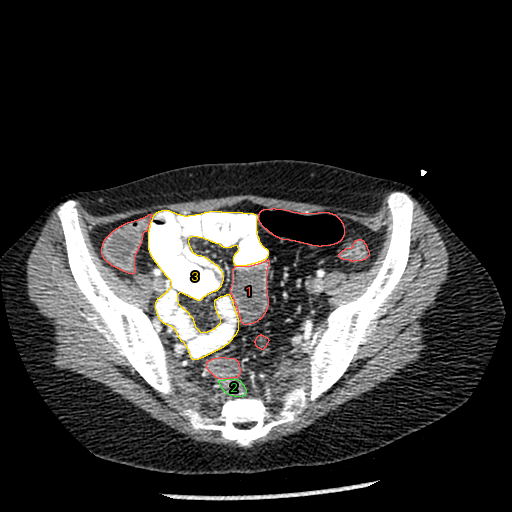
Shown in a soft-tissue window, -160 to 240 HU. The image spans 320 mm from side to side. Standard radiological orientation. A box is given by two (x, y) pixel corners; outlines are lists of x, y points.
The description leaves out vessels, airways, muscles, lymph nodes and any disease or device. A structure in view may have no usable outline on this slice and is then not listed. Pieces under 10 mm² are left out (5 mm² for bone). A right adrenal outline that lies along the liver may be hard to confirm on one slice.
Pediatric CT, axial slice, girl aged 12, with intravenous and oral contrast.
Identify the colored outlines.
1: large intestine
2: rectum
3: small intestine
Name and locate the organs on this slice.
[{"structure": "small intestine", "location": ["outline (161, 210) (185, 216) (209, 211) (253, 213) (256, 215) (259, 241) (268, 250) (267, 257) (261, 261) (235, 265) (236, 245) (223, 247) (202, 237) (189, 238) (192, 251) (217, 265) (223, 280) (217, 290) (200, 300) (180, 292) (178, 303) (201, 332) (213, 329) (220, 322) (214, 306) (214, 300) (220, 296) (230, 295) (238, 318) (238, 330) (232, 339) (198, 359) (190, 357) (175, 330) (159, 319) (155, 309) (157, 298) (171, 285) (148, 249) (150, 222) (153, 215)"]},
{"structure": "large intestine", "location": ["outline (148, 214) (152, 215) (149, 220) (147, 230) (142, 235) (141, 243) (134, 257) (134, 273) (132, 274) (123, 271) (107, 262) (101, 254) (101, 247) (104, 239) (119, 226) (142, 218)", "outline (219, 357) (236, 359) (239, 363) (240, 368) (239, 375) (237, 377) (229, 378) (215, 377) (207, 369) (206, 362) (213, 358)", "outline (268, 259) (269, 264) (266, 271) (267, 309) (263, 316) (257, 321) (243, 324) (230, 293) (232, 269) (235, 266) (250, 266)", "(254, 334)-(269, 349)", "outline (272, 208) (299, 213) (329, 212) (335, 214) (343, 223) (344, 235) (337, 243) (321, 246) (281, 239) (264, 228) (258, 220) (258, 214) (261, 210)", "outline (358, 239) (364, 241) (369, 251) (369, 255) (365, 259) (351, 261) (348, 259) (340, 258) (338, 256) (338, 254) (342, 250) (345, 248) (350, 248) (353, 245) (354, 241)"]},
{"structure": "rectum", "location": ["outline (224, 379) (240, 380) (246, 389) (245, 394) (242, 396) (234, 396) (226, 393) (221, 388) (218, 382) (219, 380)"]},
{"structure": "bones", "location": ["outline (69, 201) (75, 203) (73, 207) (84, 242) (106, 285) (120, 299) (136, 304) (151, 322) (164, 352) (169, 385) (166, 393) (151, 385) (130, 363) (112, 331) (78, 287) (70, 268) (58, 213)", "outline (300, 389) (303, 390) (305, 394) (303, 405) (301, 405) (302, 399) (298, 398) (293, 400) (285, 410) (286, 412) (293, 412) (293, 419) (272, 426) (264, 435) (251, 440) (247, 444) (242, 444) (236, 439) (228, 439) (217, 429) (196, 428) (192, 423) (190, 413) (187, 411) (190, 410) (192, 413) (196, 413) (201, 420) (200, 423) (205, 426) (212, 424) (224, 426) (226, 422) (224, 419) (221, 419) (225, 417) (222, 415) (222, 409) (228, 401) (254, 399) (259, 400) (265, 408) (262, 424) (265, 426) (273, 421) (276, 422) (285, 418) (282, 412) (287, 405) (287, 398) (294, 391) with a hole (248, 419) (254, 419) (258, 423) (249, 430) (239, 430) (232, 425) (234, 421) (244, 421)", "outline (396, 193) (404, 194) (412, 203) (409, 251) (403, 273) (375, 312) (377, 315) (366, 328) (365, 341) (357, 345) (343, 373) (311, 399) (312, 356) (329, 327) (330, 314) (343, 303) (360, 297) (382, 266) (393, 225) (388, 200)"]},
{"structure": "skin surface", "location": ["outline (264, 160) (300, 160) (336, 166) (405, 184) (429, 201) (486, 270) (501, 299) (501, 325) (479, 379) (466, 399) (440, 420) (382, 449) (340, 463) (239, 475) (188, 476) (137, 469) (102, 458) (80, 441) (58, 417) (24, 363) (1, 297) (1, 253) (63, 196) (110, 188) (186, 166)"]}]